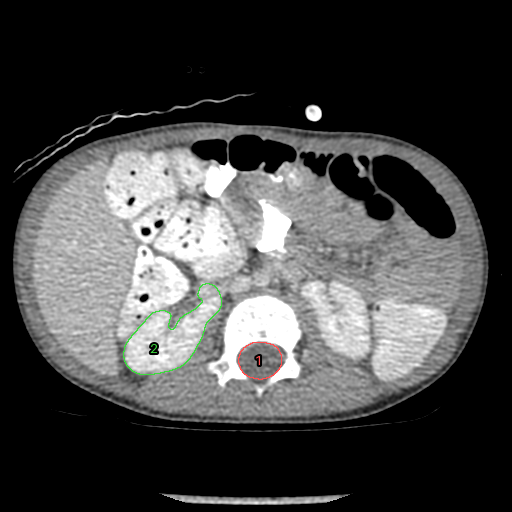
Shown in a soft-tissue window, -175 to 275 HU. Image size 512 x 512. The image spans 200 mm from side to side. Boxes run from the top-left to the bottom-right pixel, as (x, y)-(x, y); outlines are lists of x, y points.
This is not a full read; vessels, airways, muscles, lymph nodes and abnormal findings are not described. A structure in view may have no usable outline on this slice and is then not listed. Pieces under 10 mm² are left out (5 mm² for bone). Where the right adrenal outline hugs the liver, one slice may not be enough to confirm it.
Transverse CT slice, boy aged 3, IV and oral contrast given.
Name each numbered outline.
1: vertebral canal
2: right kidney
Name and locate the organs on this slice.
[{"structure": "liver", "location": ["outline (102, 157) (106, 159) (100, 184) (103, 201) (126, 232) (132, 249) (129, 279) (114, 321) (118, 356) (118, 373) (114, 377) (86, 367) (60, 346) (40, 313) (33, 282) (36, 235) (49, 200) (73, 173)"]},
{"structure": "large bowel", "location": ["outline (175, 146) (186, 147) (193, 154) (202, 176) (201, 193) (229, 216) (243, 242) (248, 260) (238, 271) (195, 283) (177, 302) (150, 311) (120, 344) (117, 319) (131, 282) (136, 243) (130, 228) (106, 203) (104, 176) (113, 155) (119, 150)", "outline (378, 299) (433, 304) (447, 317) (445, 330) (426, 359) (410, 374) (391, 382) (378, 380) (369, 364) (374, 343) (371, 305)"]},
{"structure": "right kidney", "location": ["outline (205, 283) (217, 288) (221, 306) (206, 323) (202, 337) (190, 358) (180, 367) (169, 371) (154, 374) (139, 374) (132, 371) (123, 357) (124, 346) (131, 335) (152, 312) (159, 310) (170, 313) (168, 326) (172, 329) (180, 317) (202, 301) (197, 293) (199, 287)"]},
{"structure": "small bowel", "location": ["outline (240, 132) (254, 132) (313, 149) (396, 153) (417, 163) (442, 190) (459, 220) (463, 277) (455, 309) (448, 313) (436, 303) (403, 297) (381, 296) (368, 302) (357, 287) (335, 276) (311, 277) (294, 284) (273, 267) (255, 266) (232, 217) (202, 192) (202, 169) (189, 143)"]},
{"structure": "vertebral canal", "location": ["outline (252, 342) (266, 342) (273, 344) (278, 348) (281, 354) (281, 365) (273, 375) (258, 379) (247, 376) (240, 369) (238, 363) (240, 351) (243, 347)"]},
{"structure": "left kidney", "location": ["outline (332, 279) (356, 289) (366, 306) (370, 349) (364, 357) (357, 360) (350, 359) (325, 345) (313, 309) (299, 293) (302, 284) (306, 281) (319, 280) (328, 285)"]},
{"structure": "bone", "location": ["outline (258, 297) (273, 298) (293, 310) (300, 330) (300, 336) (291, 350) (299, 366) (298, 375) (294, 378) (282, 378) (270, 384) (270, 378) (285, 363) (287, 352) (280, 345) (259, 340) (245, 345) (236, 355) (236, 363) (246, 378) (230, 378) (222, 386) (218, 383) (218, 375) (211, 371) (208, 365) (218, 361) (224, 353) (224, 332) (232, 310) (243, 300)"]},
{"structure": "body surface (skin)", "location": ["outline (182, 121) (216, 124) (243, 132) (313, 128) (377, 134) (409, 144) (444, 165) (462, 185) (475, 209) (488, 259) (487, 284) (477, 321) (451, 366) (420, 392) (380, 413) (349, 421) (306, 425) (224, 425) (156, 419) (102, 399) (61, 375) (30, 337) (14, 288) (14, 235) (26, 196) (38, 174) (50, 161) (83, 141) (112, 132)"]}]